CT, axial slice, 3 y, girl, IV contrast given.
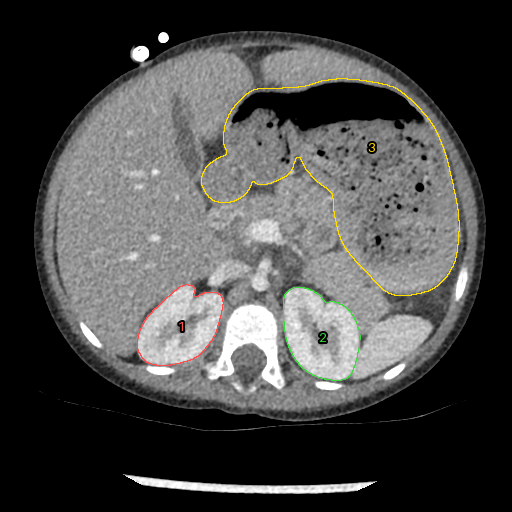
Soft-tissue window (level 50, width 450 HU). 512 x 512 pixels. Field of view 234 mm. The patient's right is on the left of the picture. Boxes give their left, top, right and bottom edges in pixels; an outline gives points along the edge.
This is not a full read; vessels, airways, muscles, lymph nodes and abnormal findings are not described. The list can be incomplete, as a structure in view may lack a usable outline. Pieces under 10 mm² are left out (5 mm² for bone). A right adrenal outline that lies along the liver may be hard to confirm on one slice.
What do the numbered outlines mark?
1: right kidney
2: left kidney
3: stomach
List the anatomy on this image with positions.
| Label | Position |
|---|---|
| Liver | outline (215, 51) (234, 53) (253, 76) (251, 86) (227, 110) (218, 140) (211, 145) (202, 140) (180, 87) (175, 87) (169, 94) (166, 125) (179, 170) (196, 188) (204, 205) (205, 223) (227, 247) (228, 255) (206, 278) (183, 282) (157, 301) (137, 325) (134, 351) (123, 357) (110, 350) (94, 334) (64, 288) (57, 256) (56, 222) (66, 171) (86, 129) (117, 95) (160, 68); outline (290, 49) (312, 50) (337, 56) (359, 66) (381, 81) (353, 76) (323, 77) (292, 85) (276, 85) (264, 81) (260, 74) (262, 58) (274, 52) |
| Right kidney | outline (185, 284) (195, 288) (194, 296) (204, 292) (217, 292) (221, 295) (223, 304) (215, 335) (193, 359) (170, 365) (148, 363) (137, 349) (139, 330) (152, 310) (179, 286) |
| Gallbladder | outline (176, 89) (179, 89) (182, 92) (185, 106) (204, 155) (200, 174) (194, 182) (186, 177) (182, 169) (174, 149) (170, 132) (169, 106) (172, 94) |
| Stomach | outline (336, 78) (366, 80) (397, 88) (421, 109) (439, 136) (453, 183) (459, 231) (453, 266) (447, 276) (428, 291) (394, 295) (383, 290) (371, 278) (340, 239) (332, 194) (310, 175) (299, 157) (286, 176) (267, 184) (253, 181) (247, 192) (234, 201) (214, 201) (201, 185) (205, 167) (226, 153) (224, 125) (231, 109) (246, 93) (257, 88) (297, 87) |
| Duodenum | outline (244, 197) (246, 199) (243, 205) (230, 222) (218, 229) (213, 229) (208, 225) (207, 213) (209, 208) (213, 204) (231, 204) |
| Pancreas | outline (259, 192) (269, 192) (274, 195) (299, 220) (301, 223) (300, 227) (293, 233) (287, 235) (284, 233) (278, 221) (273, 217) (257, 216) (249, 222) (243, 232) (238, 236) (222, 231) (222, 229) (232, 222) (238, 215) (246, 201) (252, 195); outline (336, 250) (343, 250) (349, 256) (380, 289) (381, 295) (391, 306) (390, 312) (381, 316) (365, 335) (361, 333) (358, 320) (347, 305) (314, 285) (303, 275) (303, 268) (309, 260) |
| Small bowel | outline (292, 175) (310, 177) (325, 196) (336, 235) (335, 245) (329, 251) (309, 255) (298, 243) (298, 235) (303, 224) (274, 191) (274, 187) (279, 181) |
| Left kidney | outline (293, 287) (313, 290) (326, 302) (342, 304) (353, 315) (360, 339) (355, 365) (347, 378) (331, 380) (317, 377) (303, 369) (293, 357) (286, 341) (283, 321) (283, 297) |
| Spleen | outline (395, 315) (411, 315) (424, 318) (431, 323) (431, 331) (408, 354) (376, 372) (355, 378) (353, 374) (365, 339) (377, 323) |
| Bone | left=80, top=322, right=101, bottom=347; left=147, top=366, right=173, bottom=375; outline (250, 304) (264, 307) (275, 320) (277, 363) (283, 379) (283, 384) (279, 388) (262, 377) (261, 374) (267, 358) (264, 351) (251, 342) (238, 346) (232, 352) (230, 359) (234, 370) (231, 374) (219, 375) (212, 379) (209, 377) (209, 368) (216, 365) (221, 355) (228, 320) (236, 309); left=316, top=381, right=340, bottom=390; left=384, top=363, right=404, bottom=379; left=455, top=269, right=467, bottom=299 |
| Body surface (skin) | outline (252, 30) (328, 38) (365, 50) (393, 65) (418, 86) (449, 121) (472, 162) (483, 197) (485, 243) (479, 285) (469, 314) (444, 355) (425, 374) (397, 393) (359, 411) (310, 423) (173, 407) (115, 385) (85, 363) (60, 332) (44, 298) (36, 266) (34, 220) (40, 183) (56, 144) (79, 111) (125, 70) (139, 66) (177, 42) (217, 33) |